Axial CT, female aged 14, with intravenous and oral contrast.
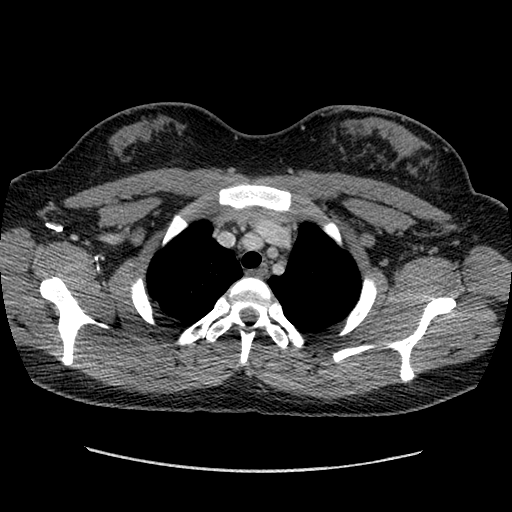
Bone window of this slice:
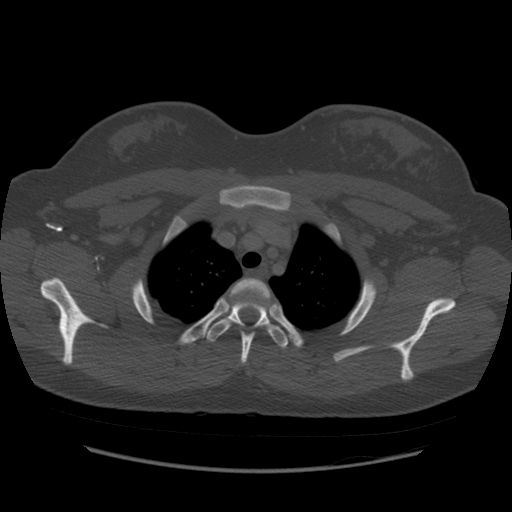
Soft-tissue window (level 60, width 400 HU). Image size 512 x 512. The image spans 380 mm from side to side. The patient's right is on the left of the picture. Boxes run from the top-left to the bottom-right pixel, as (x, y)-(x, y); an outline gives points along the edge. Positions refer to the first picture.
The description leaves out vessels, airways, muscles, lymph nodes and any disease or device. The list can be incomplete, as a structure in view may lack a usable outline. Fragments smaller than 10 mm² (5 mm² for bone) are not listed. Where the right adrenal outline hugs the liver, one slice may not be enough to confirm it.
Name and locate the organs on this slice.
| Label | Position |
|---|---|
| Right breast | outline (166, 105) (203, 110) (213, 117) (230, 135) (227, 158) (214, 164) (147, 167) (91, 184) (73, 184) (63, 177) (61, 164) (65, 155) (97, 127) (126, 112) |
| Right lung | outline (197, 222) (209, 224) (211, 238) (228, 250) (229, 265) (238, 277) (202, 317) (185, 323) (164, 311) (150, 294) (148, 270) (152, 259) (161, 250) |
| Thymus | (215, 206)-(288, 227) |
| Spinal canal | (241, 308)-(257, 321) |
| Esophagus | outline (263, 262) (266, 264) (265, 275) (250, 277) (245, 276) (243, 274) (248, 269) (257, 270) (260, 267) (261, 263) |
| Left lung | outline (306, 223) (317, 227) (347, 253) (359, 275) (359, 292) (347, 314) (326, 327) (310, 331) (297, 327) (284, 314) (282, 304) (274, 293) (274, 278) (286, 271) (300, 227) |
| Left breast | outline (338, 106) (395, 114) (427, 129) (455, 154) (464, 170) (467, 188) (458, 193) (437, 193) (342, 169) (308, 167) (286, 161) (283, 143) (287, 134) (315, 112) |
| Bones | outline (52, 277) (57, 277) (63, 282) (71, 296) (75, 299) (79, 308) (96, 322) (83, 323) (78, 328) (73, 343) (74, 349) (72, 355) (74, 357) (70, 364) (65, 364) (61, 359) (63, 357) (64, 343) (58, 329) (60, 317) (59, 310) (57, 306) (52, 301) (45, 298) (40, 291) (41, 283); (99, 324)-(106, 327); outline (139, 280) (141, 280) (143, 284) (144, 292) (149, 303) (151, 310) (151, 318) (153, 321) (152, 323) (146, 321) (142, 317) (133, 303) (132, 289); outline (176, 216) (179, 216) (186, 223) (186, 225) (180, 231) (164, 242) (164, 237); outline (244, 278) (258, 279) (265, 284) (270, 293) (267, 302) (270, 305) (276, 303) (280, 306) (283, 316) (299, 334) (302, 340) (301, 345) (296, 346) (289, 338) (284, 348) (277, 345) (268, 333) (266, 325) (254, 326) (259, 312) (247, 307) (238, 312) (243, 325) (231, 322) (229, 327) (214, 341) (200, 336) (189, 344) (182, 344) (180, 342) (182, 334) (207, 315) (219, 299) (222, 297) (232, 306) (230, 290) with a hole (268, 313) (289, 332) (287, 336) (278, 326) (269, 322); (219, 185)-(290, 210); (240, 332)-(254, 363); (325, 223)-(340, 240); outline (359, 346) (373, 347) (349, 355) (339, 361) (334, 360) (333, 356) (336, 352) (346, 348) (355, 348); outline (365, 281) (370, 281) (373, 284) (376, 292) (374, 300) (364, 318) (354, 328) (344, 334) (341, 334) (347, 324) (347, 320) (350, 314) (360, 300) (362, 288); outline (444, 297) (451, 298) (455, 302) (455, 306) (447, 313) (439, 313) (430, 320) (426, 326) (424, 333) (412, 346) (410, 351) (409, 364) (412, 369) (413, 376) (408, 380) (403, 380) (400, 376) (402, 356) (397, 349) (389, 347) (388, 345) (409, 337) (417, 329) (424, 309) (431, 301) (431, 298) |
| Skin surface | outline (154, 102) (185, 102) (200, 106) (248, 134) (276, 132) (325, 106) (373, 106) (413, 118) (446, 140) (461, 158) (474, 187) (499, 201) (510, 219) (510, 294) (493, 349) (476, 383) (460, 395) (423, 409) (367, 417) (123, 409) (76, 401) (38, 385) (20, 354) (1, 294) (1, 218) (10, 187) (20, 175) (53, 165) (86, 131) (105, 118) (133, 106) |